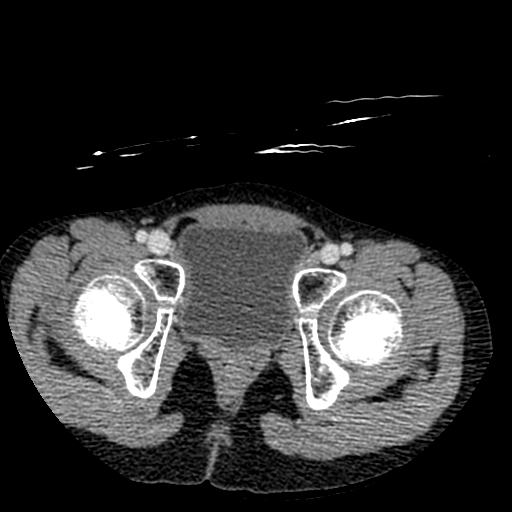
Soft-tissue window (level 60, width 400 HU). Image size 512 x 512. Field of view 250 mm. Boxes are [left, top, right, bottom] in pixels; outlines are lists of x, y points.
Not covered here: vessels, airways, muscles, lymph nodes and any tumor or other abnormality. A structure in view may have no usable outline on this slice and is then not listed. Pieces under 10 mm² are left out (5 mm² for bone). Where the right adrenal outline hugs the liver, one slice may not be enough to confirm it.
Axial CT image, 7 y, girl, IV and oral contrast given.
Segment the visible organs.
- Urinary bladder: outline 193,225 292,230 302,237 306,251 288,279 292,322 280,342 262,349 228,349 200,342 184,331 180,313 186,269 181,243 184,233
- Rectum: [215, 356, 251, 392]
- Right proximal femur: outline 103,276 124,278 142,297 143,330 139,337 124,349 103,351 96,349 80,335 74,321 74,309 80,295 91,282
- Left proximal femur: outline 364,290 380,292 393,299 403,322 403,334 398,347 383,363 376,366 344,361 335,352 328,338 340,302
- Other bones: outline 160,308 171,308 173,310 159,364 156,387 150,396 146,398 139,397 132,394 127,388 124,375 117,367 118,359 134,350 151,335 156,324 157,311; [134, 260, 184, 303]; [292, 268, 346, 311]; outline 300,318 315,319 317,323 317,338 320,345 329,354 329,357 348,374 349,383 339,391 332,404 324,409 314,409 308,405 306,400 306,368 302,337 297,321
- Skin surface: outline 232,182 258,182 285,188 349,218 417,240 453,260 477,288 491,332 491,349 485,367 447,425 401,465 353,485 297,493 262,494 205,485 146,483 120,472 85,446 54,413 35,385 20,355 1,301 1,251 27,229 52,218 139,206 186,190